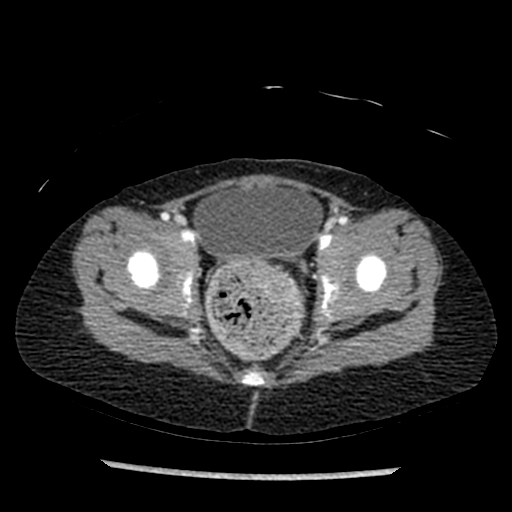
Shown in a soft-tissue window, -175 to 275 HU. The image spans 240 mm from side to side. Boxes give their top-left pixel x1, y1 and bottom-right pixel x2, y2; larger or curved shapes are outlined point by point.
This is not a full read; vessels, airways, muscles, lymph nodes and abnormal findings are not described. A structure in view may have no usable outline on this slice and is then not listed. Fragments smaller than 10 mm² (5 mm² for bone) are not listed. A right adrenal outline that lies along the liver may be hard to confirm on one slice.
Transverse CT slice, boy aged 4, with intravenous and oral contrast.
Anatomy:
Urinary bladder: outline [272, 186, 302, 190, 322, 206, 321, 222, 306, 246, 289, 255, 218, 257, 208, 254, 194, 223, 198, 203, 207, 196, 228, 190]. Rectum: outline [240, 259, 258, 259, 282, 266, 292, 276, 302, 300, 301, 320, 295, 334, 280, 349, 256, 360, 242, 359, 225, 347, 213, 333, 205, 309, 206, 290, 214, 271]. Right proximal femur: outline [136, 250, 148, 251, 154, 255, 158, 278, 156, 282, 150, 287, 143, 288, 137, 286, 130, 276, 127, 262, 129, 257]. The left proximal femur is at outline [365, 255, 377, 256, 381, 258, 384, 263, 385, 269, 382, 281, 380, 285, 374, 289, 364, 289, 360, 286, 358, 282, 358, 266, 360, 260]. Other bones: x1=182 y1=231 x2=194 y2=242; x1=182 y1=273 x2=191 y2=302; x1=242 y1=372 x2=263 y2=384; x1=320 y1=235 x2=331 y2=249; x1=321 y1=276 x2=337 y2=312. Outer skin contour: outline [233, 158, 301, 159, 351, 170, 401, 197, 446, 230, 479, 274, 495, 319, 493, 348, 477, 380, 458, 395, 388, 419, 305, 435, 265, 436, 212, 433, 168, 425, 81, 395, 33, 371, 17, 344, 16, 311, 32, 272, 52, 242, 89, 209, 125, 188, 179, 169].